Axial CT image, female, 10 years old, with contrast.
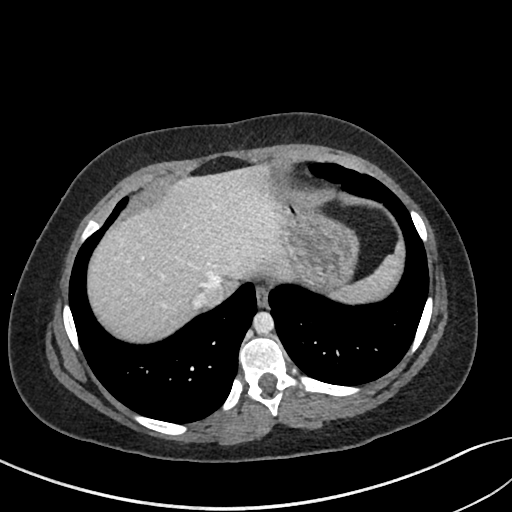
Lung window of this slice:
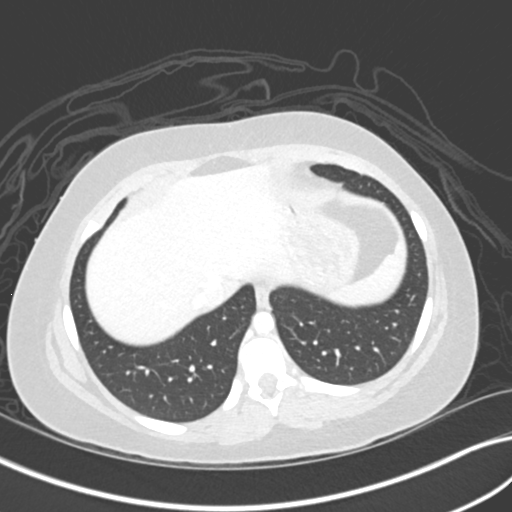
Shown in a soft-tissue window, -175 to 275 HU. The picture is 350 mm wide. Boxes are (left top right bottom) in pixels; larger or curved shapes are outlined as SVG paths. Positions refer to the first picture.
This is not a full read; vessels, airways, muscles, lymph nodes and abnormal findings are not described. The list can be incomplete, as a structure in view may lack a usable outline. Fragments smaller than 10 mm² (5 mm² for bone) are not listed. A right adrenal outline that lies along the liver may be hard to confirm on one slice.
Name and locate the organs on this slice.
Right lung: outline M123 199L125 204L91 250L85 268V295L89 309L95 321L112 338L134 346L157 344L173 336L197 316L217 308L241 286L250 284L255 292V312L237 350V370L229 392L216 409L200 419L178 423L135 411L102 384L82 350L70 308V277L74 261L82 245L105 224Z. The liver is at outline M255 166L268 173L291 270L281 276H248L219 288L190 318L152 341H130L108 330L98 319L88 292L90 261L106 235L134 213L162 200L183 178Z. The esophagus is at (256 285 267 307). The spinal canal is at (258 372 277 392). Left lung: outline M314 164H336L380 182L405 207L425 251L427 295L407 350L382 375L354 385L321 381L296 364L276 330L268 298L279 286H297L342 306H368L383 302L396 291L406 270V240L395 215L382 201L351 193L340 183L318 176L311 170Z. The stomach is at outline M285 198L339 222L356 234L358 252L352 275L347 282L337 287L321 289L299 276L280 212V203Z. Spleen: outline M398 242L403 246L401 271L396 283L384 297L369 302H346L332 297L333 292L339 288L359 282L375 272L384 259L395 252V247Z. Bones: outline M66 306L68 307L73 320L75 333L77 337V348L72 344L64 326L63 313L64 308Z; (82 220 98 239); outline M138 417L149 418L153 420L176 424L184 427L185 430L180 434L163 433L143 425L136 419Z; outline M235 380H237L241 384V391L239 393L236 403L230 408L225 409L224 404L230 394Z; outline M257 338H267L277 344L284 361L285 373L295 381L293 385H289L280 390L276 387L278 379L274 374L268 371L264 372L258 378L257 385L261 390L259 395L263 399L270 400L278 394H281L275 415L272 414L265 404L253 398L248 393L250 385L245 378L241 361V351L246 344Z; outline M303 377L311 378L335 386L356 388L357 390L353 393L343 396H336L323 392L309 391L305 388L302 382L301 379Z; outline M413 211L421 218L425 226V239H423L420 236L414 224L411 215Z; outline M430 298L432 304V311L427 328L418 346L414 350H412L424 307L428 299Z. Skin surface: outline M284 112L331 116L374 135L418 175L451 218L469 260L477 300L475 353L457 392L425 419L368 443L340 451L266 461L199 463L156 459L81 441L45 424L25 404L14 384L8 357V326L16 288L32 249L76 176L104 150L137 134L178 126L225 124Z.